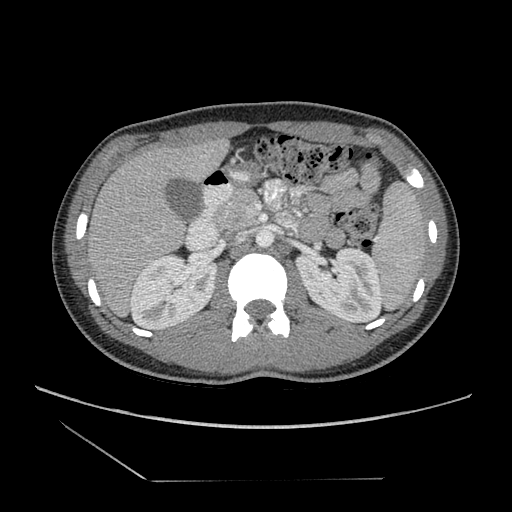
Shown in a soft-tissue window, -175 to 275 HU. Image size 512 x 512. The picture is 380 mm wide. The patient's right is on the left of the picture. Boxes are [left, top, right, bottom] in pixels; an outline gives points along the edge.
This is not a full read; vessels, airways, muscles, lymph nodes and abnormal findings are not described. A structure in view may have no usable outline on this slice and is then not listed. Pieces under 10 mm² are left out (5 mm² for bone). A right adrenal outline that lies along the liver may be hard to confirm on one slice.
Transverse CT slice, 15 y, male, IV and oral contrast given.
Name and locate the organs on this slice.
Spinal canal: outline 256,299 263,299 269,301 272,306 272,310 262,317 254,317 249,314 246,307 249,302. Liver: outline 218,139 228,139 229,145 217,168 198,182 178,176 166,181 165,202 184,224 183,241 177,248 153,258 138,272 129,293 128,313 125,317 116,316 95,281 88,256 89,223 102,186 119,166 144,152 163,147 187,147. The gallbladder is at outline 171,179 186,180 197,184 200,187 204,201 204,207 196,217 192,219 185,219 180,216 169,204 166,196 166,186. The spleen is at outline 396,180 406,183 419,202 425,224 426,244 421,270 409,293 398,307 387,311 382,304 380,274 371,250 383,216 385,191. The stomach is at outline 246,161 254,161 261,164 262,174 260,179 254,183 249,185 238,185 230,179 223,168 228,164. The pancreas is at outline 241,188 249,189 257,195 259,200 259,215 257,221 250,227 243,230 226,232 222,230 217,223 218,214 232,195. The duodenum is at outline 220,169 229,180 231,188 229,196 221,203 213,216 213,223 217,231 216,239 205,249 188,249 185,245 188,225 203,213 206,206 202,183 208,175. Small intestine at outline 364,163 373,165 379,172 379,184 370,201 338,210 332,215 333,223 346,236 338,248 331,248 322,240 309,243 290,233 272,219 272,213 260,194 260,185 268,178 277,177 297,186 316,186 326,176 352,167 359,169. Large intestine at outline 271,132 282,132 320,145 347,144 352,148 354,157 350,165 334,173 325,173 314,184 295,183 270,169 255,156 251,149 257,137; outline 371,203 377,203 379,205 381,214 371,246 367,249 362,249 357,246 346,231 335,222 334,217 338,212 347,212; outline 370,150 373,150 380,154 383,160 382,165 376,166 366,158 365,153. Right kidney at outline 168,254 180,256 185,264 191,267 201,267 214,262 216,276 213,291 209,301 183,321 164,329 147,329 139,326 132,318 132,288 146,265. The left kidney is at outline 345,248 354,248 369,255 377,271 381,308 379,314 369,321 347,321 318,305 310,298 296,268 295,259 302,254 334,258 339,250. Bones at outline 82,214 85,215 87,220 83,234 80,237 78,237 76,235 76,226 78,219; [88, 281, 99, 303]; [134, 329, 149, 335]; outline 247,254 266,254 283,268 287,286 281,303 289,322 289,332 286,336 276,334 270,329 269,322 275,306 267,299 258,298 244,306 251,325 250,331 243,337 235,340 232,338 232,325 237,305 228,290 228,277 236,263; [368, 320, 382, 328]; outline 414,170 416,170 419,173 423,181 422,185 419,187 415,187 408,180 408,177; [414, 281, 423, 299]; [428, 222, 437, 240]. The skin surface is at outline 282,101 325,104 376,116 400,129 425,156 447,191 459,234 457,270 442,309 426,331 393,360 367,373 338,381 302,383 276,377 256,377 226,385 176,383 142,375 113,361 77,327 62,301 54,276 54,225 75,174 103,139 124,126 204,106.